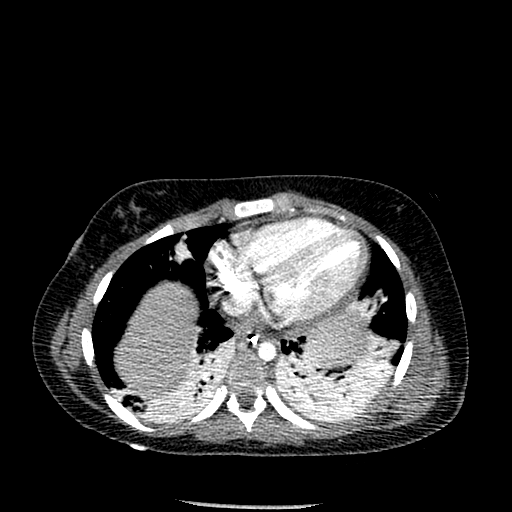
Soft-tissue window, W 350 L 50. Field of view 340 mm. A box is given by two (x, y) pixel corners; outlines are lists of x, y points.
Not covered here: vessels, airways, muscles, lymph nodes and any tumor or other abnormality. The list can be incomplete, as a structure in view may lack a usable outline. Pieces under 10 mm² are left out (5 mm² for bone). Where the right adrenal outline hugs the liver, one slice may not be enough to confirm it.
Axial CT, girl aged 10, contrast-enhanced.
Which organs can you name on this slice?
Right breast, right lung, liver, heart, spinal canal, esophagus, left breast and left lung.
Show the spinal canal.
At (236, 389)-(256, 405).
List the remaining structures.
Right breast: outline (162, 179) (207, 180) (212, 184) (212, 191) (199, 206) (129, 239) (93, 263) (84, 262) (80, 257) (80, 242) (98, 210) (117, 192) (131, 184); 25.1 cm²
Right lung: outline (217, 224) (225, 225) (225, 232) (211, 244) (202, 262) (205, 295) (207, 307) (221, 317) (229, 336) (214, 347) (210, 347) (209, 340) (202, 344) (208, 329) (200, 323) (203, 310) (196, 288) (185, 278) (161, 277) (144, 290) (127, 317) (111, 355) (113, 370) (120, 384) (107, 384) (96, 363) (92, 326) (98, 306) (116, 272) (136, 251) (168, 236) (177, 238) (167, 258) (180, 265) (193, 258) (186, 241) (188, 232); 31.4 cm²
Liver: outline (167, 279) (182, 282) (193, 292) (199, 308) (197, 324) (188, 366) (179, 383) (165, 394) (143, 394) (133, 390) (118, 376) (114, 350) (142, 297) (154, 285); outline (350, 311) (362, 316) (368, 324) (368, 341) (364, 351) (357, 359) (345, 365) (329, 367) (317, 363) (309, 355) (307, 349) (310, 331) (324, 320); 43.4 cm²
Heart: outline (287, 213) (321, 216) (360, 233) (370, 248) (369, 267) (363, 282) (338, 309) (301, 326) (270, 329) (228, 321) (212, 307) (206, 290) (204, 268) (211, 248) (223, 234) (239, 224); 67.7 cm²
Esophagus: (242, 330)-(261, 351); 1.5 cm²
Left breast: outline (322, 176) (366, 180) (390, 187) (408, 197) (423, 211) (433, 226) (443, 248) (444, 258) (436, 263) (420, 261) (365, 217) (312, 196) (307, 190) (308, 183); 23.1 cm²
Left lung: outline (376, 245) (385, 253) (392, 264) (403, 289) (406, 318) (405, 338) (403, 340) (382, 335) (372, 327) (374, 318) (388, 300) (388, 294) (381, 286) (371, 293) (363, 292) (364, 286) (372, 271) (372, 255) (374, 246); 10.1 cm²
Bones: (81, 330)-(93, 363); outline (108, 273) (110, 273) (111, 276) (107, 287) (101, 298) (98, 301) (94, 302) (93, 297) (97, 287) (104, 276); outline (106, 396) (110, 396) (118, 400) (122, 408) (129, 412) (139, 423) (149, 428) (150, 430) (138, 429) (121, 419) (109, 406) (106, 400); (149, 225)-(172, 241); outline (222, 386) (225, 386) (227, 392) (223, 400) (213, 413) (203, 419) (194, 420) (193, 418) (199, 413) (198, 411) (201, 411) (213, 401) (218, 388); outline (232, 395) (235, 397) (238, 403) (238, 409) (242, 412) (252, 412) (255, 409) (254, 402) (259, 396) (265, 402) (265, 406) (253, 421) (251, 429) (249, 431) (247, 430) (242, 421) (228, 407) (227, 402); (235, 200)-(273, 216); outline (268, 386) (270, 386) (271, 389) (275, 392) (278, 399) (288, 410) (305, 420) (311, 425) (311, 427) (305, 428) (297, 426) (280, 415) (266, 395) (266, 388); outline (377, 236) (385, 240) (394, 251) (399, 261) (399, 266) (396, 266) (392, 262) (378, 241); outline (408, 345) (411, 346) (411, 355) (409, 358) (409, 362) (403, 375) (396, 382) (396, 371); (406, 294)-(416, 320)
Skin surface: outline (280, 174) (346, 176) (379, 182) (401, 191) (425, 212) (445, 251) (461, 300) (467, 333) (469, 364) (465, 395) (451, 420) (419, 441) (388, 451) (280, 458) (186, 456) (141, 451) (111, 440) (69, 415) (51, 395) (38, 372) (32, 349) (32, 329) (44, 291) (97, 210) (118, 191) (145, 180)